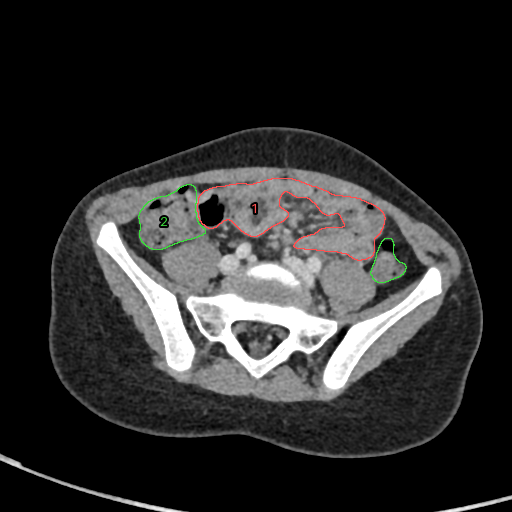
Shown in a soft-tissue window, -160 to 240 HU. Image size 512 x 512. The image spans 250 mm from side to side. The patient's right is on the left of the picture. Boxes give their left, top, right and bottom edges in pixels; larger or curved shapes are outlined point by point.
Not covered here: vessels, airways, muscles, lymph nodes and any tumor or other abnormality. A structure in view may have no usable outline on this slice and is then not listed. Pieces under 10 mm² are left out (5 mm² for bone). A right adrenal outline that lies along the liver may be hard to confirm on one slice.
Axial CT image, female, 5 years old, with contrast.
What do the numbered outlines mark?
1: small bowel
2: large bowel
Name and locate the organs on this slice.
The small bowel is at outline (271, 178) (292, 178) (335, 195) (360, 198) (378, 207) (385, 219) (374, 239) (373, 255) (357, 260) (336, 251) (294, 247) (294, 243) (303, 236) (321, 228) (344, 224) (337, 213) (326, 215) (308, 198) (296, 197) (286, 191) (281, 195) (279, 205) (288, 212) (288, 216) (257, 236) (244, 233) (228, 219) (213, 228) (206, 227) (199, 220) (197, 203) (204, 190) (236, 183) (252, 184). Large bowel: outline (186, 184) (195, 187) (196, 217) (205, 229) (205, 233) (162, 249) (149, 248) (139, 237) (138, 215) (140, 210) (148, 201) (165, 196); left=370, top=238, right=406, bottom=282. Bone at outline (107, 223) (114, 225) (125, 250) (134, 263) (149, 278) (174, 296) (181, 321) (193, 346) (191, 363) (186, 369) (178, 370) (168, 364) (164, 340) (146, 299) (120, 265) (99, 245) (98, 236) (102, 227); outline (222, 294) (233, 294) (247, 302) (293, 307) (310, 316) (333, 321) (336, 329) (313, 350) (307, 352) (296, 349) (262, 375) (255, 376) (222, 342) (202, 335) (187, 305) (187, 300) (192, 296) (209, 298) with a hole (237, 319) (261, 319) (278, 323) (289, 330) (289, 335) (269, 355) (254, 360) (244, 352) (231, 332) (230, 325); outline (263, 264) (273, 264) (288, 271) (291, 273) (297, 282) (294, 285) (291, 285) (276, 278) (258, 277) (250, 274) (249, 272) (252, 268); outline (432, 268) (439, 273) (440, 291) (418, 304) (381, 333) (360, 356) (340, 387) (329, 387) (324, 382) (324, 372) (332, 355) (348, 331) (355, 324) (382, 314) (402, 302). Body surface (skin): outline (258, 127) (311, 130) (358, 149) (429, 204) (462, 242) (481, 301) (481, 336) (457, 412) (450, 423) (429, 441) (392, 455) (336, 459) (292, 451) (241, 435) (151, 435) (127, 429) (96, 415) (78, 402) (58, 378) (48, 346) (51, 265) (60, 233) (79, 201) (93, 188) (122, 172) (232, 132).